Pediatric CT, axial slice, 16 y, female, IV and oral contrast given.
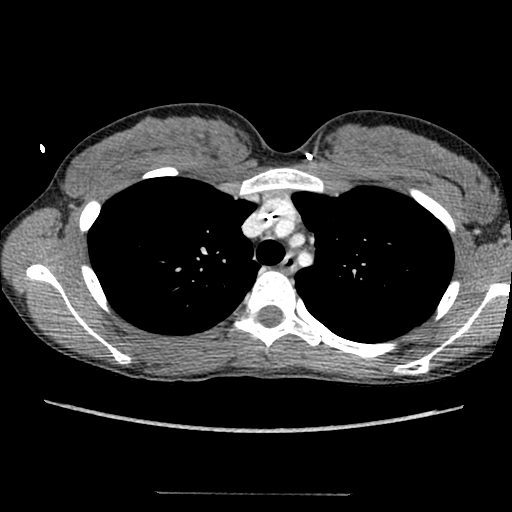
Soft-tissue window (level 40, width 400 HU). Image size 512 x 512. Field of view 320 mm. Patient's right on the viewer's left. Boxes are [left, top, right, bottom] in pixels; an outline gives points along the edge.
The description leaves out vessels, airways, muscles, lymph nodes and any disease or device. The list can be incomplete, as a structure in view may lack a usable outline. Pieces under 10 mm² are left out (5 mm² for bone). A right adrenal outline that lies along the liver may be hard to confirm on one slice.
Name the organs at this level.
Right breast, right lung, spinal canal, esophagus, left lung and left breast.
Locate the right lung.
Outline 151,178 183,178 202,182 230,196 235,202 244,200 254,206 239,229 251,245 251,259 258,265 255,278 227,315 200,331 180,335 158,333 125,319 108,300 92,265 88,234 102,207 127,188 with a hole 201,245 208,250 209,258 199,253.
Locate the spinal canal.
Outline 267,306 274,306 278,308 282,313 281,321 274,326 267,327 262,325 258,321 258,313 261,309.
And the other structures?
Right breast: outline 182,103 208,104 236,112 258,134 258,153 233,164 172,152 146,153 113,165 80,197 69,197 61,192 58,187 60,167 82,141 132,114
Esophagus: outline 292,255 296,257 298,265 292,273 285,274 281,271 280,267 285,259
Left lung: outline 364,186 400,194 418,204 445,229 453,251 451,276 433,310 420,323 382,341 356,341 335,333 308,310 296,288 296,275 316,264 316,235 306,226 293,196 308,192 339,198
Left breast: outline 363,110 424,120 476,150 493,168 502,186 503,210 498,220 488,226 473,221 466,212 460,189 435,173 413,167 337,163 316,153 312,138 320,127 343,114
Bones: outline 35,264 40,264 49,270 61,286 70,305 78,316 93,332 97,334 105,342 120,353 126,355 129,358 129,360 123,359 121,361 126,363 119,362 105,344 84,328 75,318 75,316 67,306 61,293 56,287 49,282 43,280 31,279 26,274 26,270 30,266; outline 91,201 94,201 99,205 99,212 91,225 86,230 82,230 79,225 79,218 84,208; outline 83,266 88,267 97,278 105,297 105,305 107,308 106,310 96,301 88,289 82,273; [143, 167, 177, 177]; outline 262,269 262,273 273,271 283,275 294,292 295,301 300,300 309,314 333,334 361,344 392,344 391,349 366,358 330,346 322,340 316,345 311,345 294,333 284,334 267,346 258,337 235,325 236,322 247,319 252,314 248,301 with a hole 267,304 278,306 285,316 279,325 272,328 255,323 252,317; outline 280,168 294,169 313,176 321,181 323,185 322,189 320,191 312,189 276,188 243,194 240,193 242,184 246,180 268,170; outline 437,348 441,349 437,351 429,359 428,368 426,371 419,373 417,375 410,375 401,371 394,370 397,366 408,364 410,362 421,359; outline 412,190 417,190 425,194 439,204 449,214 454,223 455,228 451,230 432,212 418,202 412,195; outline 453,282 457,282 459,284 457,295 448,310 437,319 436,317 438,314 438,306 440,301 448,287; outline 495,283 508,284 509,291 507,294 497,295 490,299 480,309 477,316 463,333 449,343 443,345 468,321 480,307 490,286
Skin surface: outline 186,102 216,104 236,112 278,150 296,148 332,118 359,110 389,111 421,118 448,130 475,149 502,183 503,197 510,214 510,299 489,356 463,373 418,385 367,387 297,377 226,377 197,383 156,383 127,379 84,365 46,344 23,321 1,291 1,229 42,193 63,160 89,135 134,112